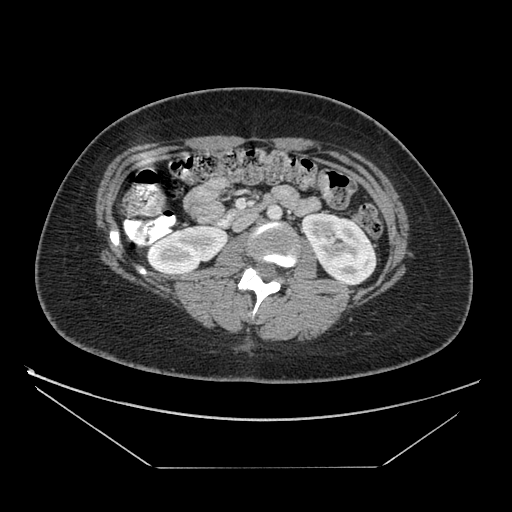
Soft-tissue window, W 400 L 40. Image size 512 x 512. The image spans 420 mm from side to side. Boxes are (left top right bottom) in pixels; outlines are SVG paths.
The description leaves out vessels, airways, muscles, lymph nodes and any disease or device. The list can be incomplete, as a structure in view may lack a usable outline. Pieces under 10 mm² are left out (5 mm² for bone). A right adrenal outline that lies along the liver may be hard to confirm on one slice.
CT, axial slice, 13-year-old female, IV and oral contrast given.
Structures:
Duodenum at outline M283 184L291 186L297 196L302 200L311 196H315L320 202L319 208L308 213L297 215L282 204L274 202L266 205L259 211L248 212L237 217L228 228L217 226L213 223L221 218L229 209L241 210L260 203L263 200V195L265 193L274 187Z; 9.9 cm². Small intestine at outline M214 177H222L229 182L228 187L220 196V201L224 207V211L214 221L208 223L197 222L184 209L182 204L183 198L193 187Z; 10.2 cm². Large intestine: outline M142 167H152L157 171L176 216L174 228L143 249L137 247L126 235L118 211L122 194L134 174Z; outline M244 147L261 148L268 154L273 150H281L309 158L317 164L319 171L332 168L347 174L355 180L357 189L347 206L337 210L329 206L316 190H303L289 181L247 184L215 175L187 186L167 168L168 162L174 158Z; outline M364 203L372 204L376 208L379 215L383 227V232L377 239L372 238L367 231L352 217V215L359 206Z; 65.9 cm². Right kidney: outline M197 226H213L226 234L227 240L224 245L209 259L201 260L195 269L179 274L163 273L148 261L147 253L153 244L178 230Z; 18.2 cm². Left kidney at outline M314 213L331 214L348 219L363 232L375 256V266L367 277L358 283L349 285L340 282L325 269L302 227V220Z; 24.1 cm². Bones: (110 231 118 244); outline M249 268L254 270L265 284L272 281H276L280 285L277 291L268 294L261 301L257 310L254 313L253 311L257 301L256 293L252 289H241L238 286L244 272Z; (258 223 277 232); outline M268 255H280L290 257L294 262L293 265L287 267L283 266L275 262L266 260L264 258Z. The skin surface is at outline M234 86L298 90L348 104L383 125L425 169L461 225L473 271L467 316L457 335L445 347L407 367L347 381L298 385L206 382L153 375L112 363L79 349L54 329L38 299L34 264L50 206L76 159L101 131L133 110L178 94Z.